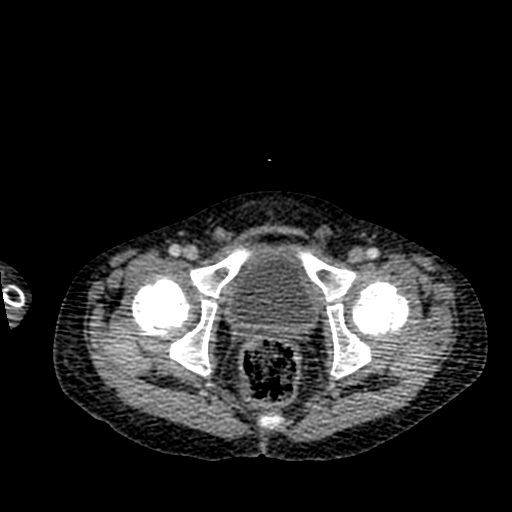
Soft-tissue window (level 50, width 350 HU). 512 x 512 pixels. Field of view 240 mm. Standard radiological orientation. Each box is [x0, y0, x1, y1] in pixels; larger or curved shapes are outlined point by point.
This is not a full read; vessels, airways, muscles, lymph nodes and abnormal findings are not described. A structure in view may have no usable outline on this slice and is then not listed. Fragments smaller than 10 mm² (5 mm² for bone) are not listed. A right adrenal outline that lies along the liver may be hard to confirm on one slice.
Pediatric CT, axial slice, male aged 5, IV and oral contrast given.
On this slice:
The right femoral head is at [132, 280, 188, 335]. The urinary bladder is at outline 270,251 282,251 291,255 309,286 315,313 309,323 302,327 267,330 244,327 230,319 229,298 238,277 255,257. The rectum is at outline 255,338 287,340 294,344 303,356 304,375 301,389 295,400 286,407 280,409 252,407 243,402 236,392 233,379 236,356 244,344. Left femoral head at outline 376,281 392,283 401,291 407,301 407,321 401,329 390,335 369,335 357,326 353,318 352,304 354,297 363,287. Other bones: outline 202,300 208,300 215,303 217,306 213,315 214,318 211,329 209,331 210,335 207,347 207,360 210,371 206,375 188,369 170,357 169,351 171,346 181,341 200,322 202,315; outline 238,250 245,251 248,254 239,266 236,274 219,290 218,296 214,297 201,292 194,284 190,273 193,270 217,264; [262, 417, 279, 425]; outline 303,253 308,253 329,266 338,269 346,269 354,274 355,276 351,286 338,301 328,301 324,297 322,289 311,279 306,271 301,257; outline 334,304 339,306 339,320 344,331 352,336 355,336 370,350 370,360 368,362 354,371 340,377 336,377 331,373 334,362 334,344 332,331 324,321 327,318 324,314 326,306. Skin surface at outline 262,190 294,191 327,200 359,218 408,238 456,268 473,288 487,327 486,359 473,383 397,437 357,455 319,461 264,457 206,460 162,453 131,441 74,403 57,379 53,342 60,306 79,271 93,258 122,242 180,220 225,198.